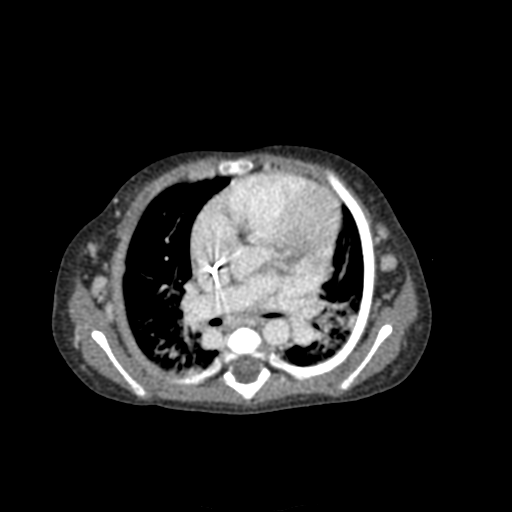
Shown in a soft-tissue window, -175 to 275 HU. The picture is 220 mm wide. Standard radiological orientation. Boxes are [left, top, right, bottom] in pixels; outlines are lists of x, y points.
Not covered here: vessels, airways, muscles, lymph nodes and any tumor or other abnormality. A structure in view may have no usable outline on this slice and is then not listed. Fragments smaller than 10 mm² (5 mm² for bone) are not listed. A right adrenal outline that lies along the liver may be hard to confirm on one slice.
Axial CT image, male under 2 years old, IV contrast given.
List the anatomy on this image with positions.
The spinal canal is at [234, 356, 257, 382]. Right lung: outline 217,176 227,178 227,183 206,201 191,225 191,275 180,289 169,290 179,314 176,320 178,335 187,351 191,353 200,348 214,355 205,364 189,362 187,354 172,345 165,350 169,363 164,365 144,353 128,320 123,292 128,248 142,214 162,191 178,183. The left lung is at [286, 343, 329, 365]; [324, 214, 363, 307]. Heart at outline 266,172 285,172 313,180 333,195 339,220 330,255 330,269 319,286 317,297 300,309 251,310 244,307 219,315 205,313 193,304 185,289 193,277 190,236 194,223 206,204 234,178. The esophagus is at [237, 317, 255, 327]. Bones at outline 94,330 99,331 104,335 113,356 124,371 140,386 144,392 143,394 140,394 136,391 114,365 103,348 92,337 91,333; outline 216,360 219,362 219,367 213,373 205,376 197,382 185,383 181,381 186,378 198,375 212,368 215,365; [220, 160, 252, 173]; outline 242,327 253,330 259,336 260,342 256,347 255,351 263,354 263,356 255,356 251,353 241,353 226,361 225,355 227,353 229,354 233,352 225,343 222,343 238,328; outline 263,368 265,368 269,372 269,376 249,398 244,397 227,384 224,379 224,375 227,372 230,372 238,383 249,384 254,382 258,378; outline 330,176 335,178 353,198 367,222 373,253 371,300 363,329 345,358 328,371 300,379 285,369 272,364 270,361 271,354 281,362 301,368 316,366 334,357 347,343 352,334 360,311 364,291 364,255 360,231 349,207 330,182; outline 386,324 391,326 391,332 379,344 369,360 349,384 345,388 343,388 341,386 342,383 358,368 365,359 372,348 380,329. Skin surface at outline 270,145 306,146 340,156 366,173 386,198 417,255 430,301 429,334 413,369 394,386 364,398 256,414 208,413 125,403 91,389 63,358 52,330 56,279 71,241 131,177 160,159 188,151 231,151.